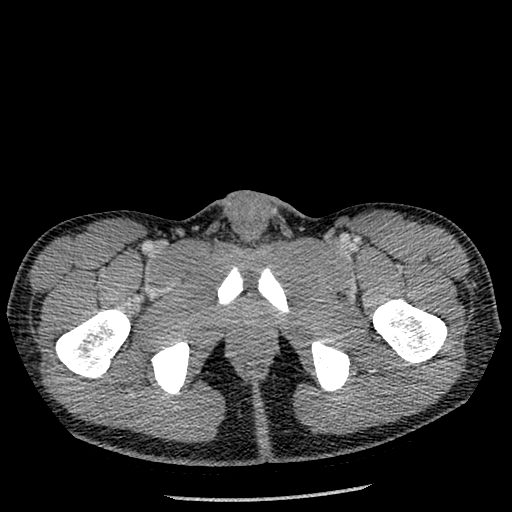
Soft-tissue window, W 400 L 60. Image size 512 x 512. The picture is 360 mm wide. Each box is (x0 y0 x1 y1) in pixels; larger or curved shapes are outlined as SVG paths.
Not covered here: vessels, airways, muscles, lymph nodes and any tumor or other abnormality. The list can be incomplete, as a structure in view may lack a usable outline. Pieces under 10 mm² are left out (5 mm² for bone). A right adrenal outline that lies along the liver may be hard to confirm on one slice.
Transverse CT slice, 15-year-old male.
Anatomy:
[{"structure": "upper right femur", "location": ["outline M106 310H115L123 314L129 322V331L103 373L97 376L76 373L60 359L56 343L63 335Z"]},
{"structure": "prostate gland", "location": ["outline M250 294L259 297L265 306L264 317L259 323L256 324L243 323L236 315V305L238 301L243 296Z"]},
{"structure": "rectum", "location": ["outline M248 327L257 328L261 332L263 337V346L260 353L256 356L246 355L240 348V335Z"]},
{"structure": "upper left femur", "location": ["outline M393 300H400L422 312L436 316L442 321L446 330L445 337L431 357L418 362H410L402 357L377 331L373 322L376 310Z"]},
{"structure": "remaining bones", "location": ["outline M178 341L184 342L189 348L187 368L183 384L179 391L177 393H168L158 383L154 375L152 359L162 349L167 348Z", "outline M233 269H236L240 275L241 290L228 303H222L218 297V289Z", "outline M266 269L270 271L285 294V300L287 305V309L285 311L280 310L271 303L260 292L258 288L259 279L263 271Z", "outline M314 342H322L326 346L339 350L347 356L349 361L348 375L341 387L330 391L323 388L320 384L316 375L312 356V344Z"]},
{"structure": "body surface (skin)", "location": ["outline M240 190L268 194L309 216H325L357 204L391 202L430 210L458 226L485 262L499 317L495 344L468 397L439 419L389 443L350 455L299 463L229 468L166 465L112 453L74 435L34 383L10 326V290L27 251L49 229L77 216L131 210L180 220Z"]}]